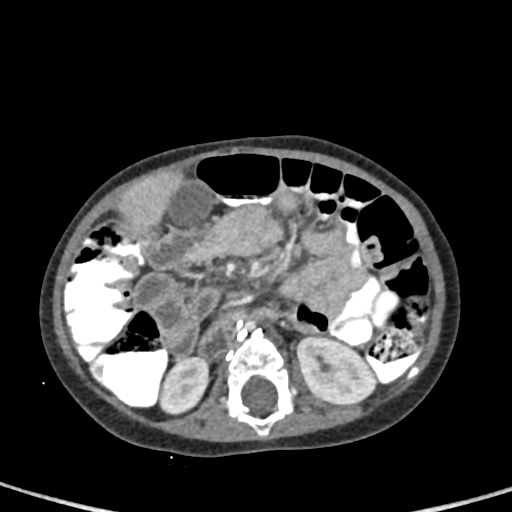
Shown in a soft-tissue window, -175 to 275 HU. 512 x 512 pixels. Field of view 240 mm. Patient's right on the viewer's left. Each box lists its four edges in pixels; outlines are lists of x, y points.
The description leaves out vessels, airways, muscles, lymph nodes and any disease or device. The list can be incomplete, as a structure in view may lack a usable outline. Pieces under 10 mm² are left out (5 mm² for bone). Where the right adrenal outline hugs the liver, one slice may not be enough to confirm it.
Axial CT image, 3 y, male, with contrast.
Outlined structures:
The spinal canal is at outline (256, 378) (264, 378) (268, 380) (272, 383) (276, 390) (276, 398) (274, 403) (270, 408) (263, 412) (256, 411) (250, 408) (244, 403) (242, 399) (242, 389) (244, 385) (248, 381). The liver is at outline (169, 170) (177, 170) (184, 175) (166, 197) (164, 209) (158, 220) (150, 226) (128, 223) (123, 218) (120, 210) (121, 196) (140, 181) (157, 173). Gallbladder: outline (188, 181) (197, 182) (203, 185) (209, 192) (211, 204) (205, 215) (196, 223) (187, 226) (177, 225) (170, 218) (166, 208) (166, 203) (174, 189) (179, 184). The duodenum is at outline (257, 308) (269, 308) (277, 315) (278, 318) (275, 321) (272, 321) (267, 317) (263, 317) (261, 319) (238, 318) (233, 323) (231, 346) (228, 349) (209, 361) (198, 354) (197, 347) (201, 337) (217, 319) (237, 310). Small intestine at outline (283, 192) (312, 200) (315, 211) (327, 217) (334, 216) (347, 204) (359, 206) (353, 224) (360, 260) (373, 273) (379, 286) (397, 297) (397, 303) (387, 312) (383, 325) (363, 344) (354, 347) (332, 337) (301, 333) (287, 320) (285, 314) (292, 302) (280, 297) (278, 288) (310, 258) (302, 244) (301, 232) (326, 226) (306, 211) (291, 218) (279, 216) (284, 227) (283, 240) (265, 253) (209, 261) (171, 273) (188, 284) (214, 286) (220, 293) (213, 310) (197, 327) (193, 350) (182, 357) (173, 357) (156, 315) (149, 308) (133, 302) (138, 281) (153, 269) (149, 263) (153, 243) (170, 232) (209, 228) (220, 216) (240, 206) (270, 206). Large intestine: outline (106, 220) (117, 220) (150, 231) (147, 261) (131, 293) (132, 304) (148, 310) (157, 321) (168, 354) (157, 399) (150, 407) (126, 405) (93, 379) (73, 348) (64, 320) (63, 285) (70, 257) (85, 235); outline (235, 151) (280, 154) (329, 164) (377, 184) (404, 208) (415, 226) (427, 260) (431, 307) (423, 351) (414, 365) (398, 378) (388, 384) (380, 382) (364, 355) (367, 345) (384, 326) (399, 299) (394, 292) (382, 287) (377, 275) (362, 259) (355, 226) (360, 204) (346, 202) (333, 214) (326, 215) (317, 210) (316, 201) (311, 197) (282, 190) (268, 204) (229, 206) (194, 175) (194, 166) (202, 157). The right kidney is at outline (191, 356) (197, 356) (203, 359) (208, 365) (208, 378) (205, 390) (198, 402) (191, 408) (180, 413) (168, 413) (162, 409) (159, 401) (164, 378) (177, 362). Left kidney: outline (306, 337) (335, 340) (358, 354) (375, 378) (373, 391) (360, 401) (349, 404) (331, 403) (314, 394) (306, 384) (297, 352) (298, 344). Bones: outline (251, 337) (265, 338) (273, 345) (282, 359) (282, 368) (287, 374) (287, 386) (291, 392) (291, 410) (272, 423) (265, 434) (260, 434) (248, 423) (232, 416) (227, 405) (229, 362) (234, 351) with a hole (253, 374) (260, 374) (269, 379) (275, 385) (278, 393) (277, 410) (263, 420) (250, 416) (240, 398) (243, 384). Skin surface: outline (282, 135) (314, 137) (361, 154) (408, 186) (433, 215) (453, 254) (460, 295) (457, 333) (441, 374) (426, 396) (402, 419) (376, 434) (340, 445) (227, 457) (185, 457) (146, 449) (120, 439) (95, 421) (72, 397) (54, 371) (43, 344) (40, 292) (46, 268) (60, 238) (82, 205) (104, 182) (139, 160) (183, 146).